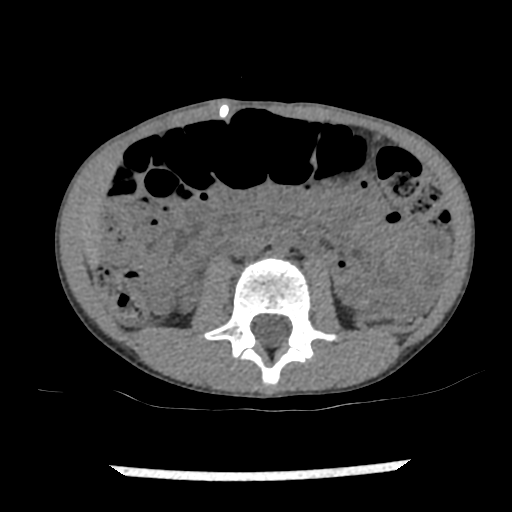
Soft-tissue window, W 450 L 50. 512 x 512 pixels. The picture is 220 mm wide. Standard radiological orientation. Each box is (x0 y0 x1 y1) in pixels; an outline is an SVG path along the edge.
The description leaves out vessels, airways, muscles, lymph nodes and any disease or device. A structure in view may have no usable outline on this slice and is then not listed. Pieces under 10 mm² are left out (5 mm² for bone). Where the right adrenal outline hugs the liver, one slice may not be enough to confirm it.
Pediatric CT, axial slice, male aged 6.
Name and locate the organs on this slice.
[{"structure": "liver", "location": ["outline M117 155L118 159L107 182L100 203L98 258L95 268L91 269L86 258L83 239L82 216L84 204L90 186L97 173L110 159Z"], "area": "3.1 cm²"},
{"structure": "small intestine", "location": ["outline M156 167L169 169L184 186L194 190L205 191L219 185L239 192L268 183L294 188L311 183L326 185L369 168L374 172L380 192L393 209L411 220L451 234L452 253L443 288L425 312L414 309L371 311L353 307L338 293L321 254L292 229L271 224L248 229L229 239L198 275L176 289V306L170 314L153 313L148 284L142 271L109 259L101 261L100 257L104 199L126 198L135 194L142 177Z"], "area": "54.0 cm²"},
{"structure": "large intestine", "location": ["outline M107 262L127 266L139 272L146 285L150 317L148 323L140 327H128L116 320L107 310L98 294L92 275L100 264Z", "outline M248 107H263L287 116L347 124L366 137L369 143L366 162L347 175L326 183L309 181L287 186L268 181L249 189H234L222 184L194 189L182 182L171 169L153 166L139 178L132 193L120 197L106 195L122 154L135 140L189 122L222 120L236 110Z", "outline M357 310L380 314L411 311L419 313L423 319L417 329L404 335L389 332H369L356 329L353 326L352 315Z", "outline M387 143L397 144L411 151L435 176L449 204L452 220L450 230L404 215L387 199L380 188L375 169V153L381 145Z"], "area": "43.3 cm²"},
{"structure": "right kidney", "location": ["outline M196 278H199L202 282V288L199 298L194 307L190 311L182 313L180 311L179 306L178 291L184 285Z"], "area": "1.1 cm²"},
{"structure": "bones", "location": ["outline M268 258L286 261L301 273L309 296L307 318L310 325L314 330L335 336L331 340L313 339L310 342L312 355L302 362L286 363L275 383L263 380L262 369L253 360L242 358L241 354L235 357L228 339H208L204 335L231 319L236 286L245 269Z with a hole M259 313L285 315L292 323L288 339L290 347L270 368L252 349L255 339L249 326Z"]},
{"structure": "skin surface", "location": ["outline M212 100L316 104L379 118L428 142L459 175L469 199L475 230L473 261L467 284L441 330L386 377L360 389L331 395L246 399L202 393L139 369L107 347L76 314L62 286L54 249L58 212L76 171L103 144L155 118Z"]}]